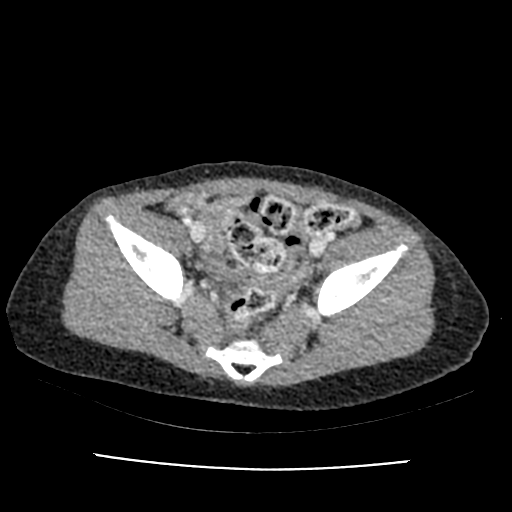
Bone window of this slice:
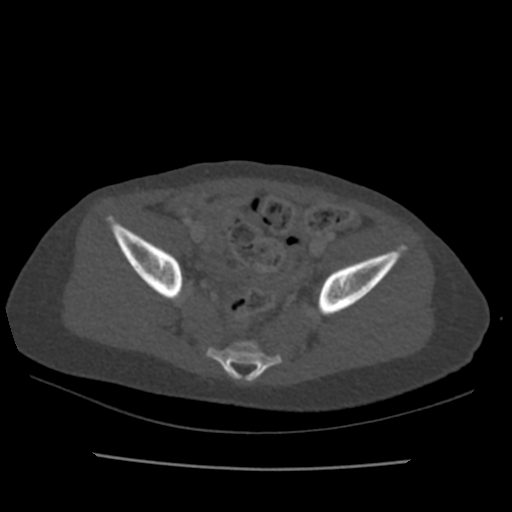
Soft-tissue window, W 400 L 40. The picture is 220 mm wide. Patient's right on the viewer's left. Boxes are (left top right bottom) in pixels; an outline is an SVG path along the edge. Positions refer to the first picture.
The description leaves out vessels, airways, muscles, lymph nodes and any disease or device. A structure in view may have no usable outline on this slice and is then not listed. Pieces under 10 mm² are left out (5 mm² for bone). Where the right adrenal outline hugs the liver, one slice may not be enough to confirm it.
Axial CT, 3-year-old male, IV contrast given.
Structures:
Small bowel: outline M191 191H212L246 198L244 206L228 209L221 216L219 229L229 253L252 274L272 275L280 272L287 260V251L281 239L295 232L303 234L309 241L307 252L311 268L307 278L280 301L274 288L266 283L245 284L221 300L198 255V249L206 236L204 223L191 215L167 213L162 206L166 199Z
Large bowel: outline M268 193L283 196L298 208L313 203L348 206L358 213L360 223L316 237L299 230L275 235L260 225L265 237H272L283 246L285 259L277 271L257 273L247 269L231 253L222 230V219L232 210L247 216L249 199Z
Rectum: outline M252 285H264L269 287L274 292L276 301L272 309L258 313L255 316L251 327L244 334L240 335L232 332L227 327L224 318V307L227 299L234 292L243 287Z
Bone: outline M110 215L122 226L160 247L177 260L183 278L182 300L176 302L165 298L136 273L114 237L110 224L106 219Z; outline M244 341L254 342L257 348L266 356L272 357L278 354L281 358V362L271 365L255 379L248 381L243 377L240 379L233 378L224 370L219 362L206 355L209 347L222 351L229 347L235 348L236 346L234 344L236 342Z with a hole M233 361L238 363H252L256 366V368L243 377L230 365Z; outline M402 244L407 248L401 253L384 277L363 297L350 306L329 315H324L318 310L319 290L332 272L346 265L395 250Z
Body surface (skin): outline M224 161L294 166L322 172L377 192L414 215L452 251L483 297L487 323L472 355L460 367L439 379L373 403L326 411H282L164 395L79 377L52 369L23 351L8 317L10 294L39 242L64 214L90 194L114 184L195 164Z